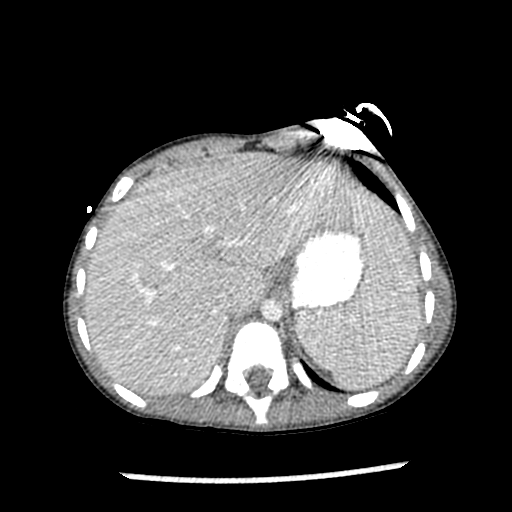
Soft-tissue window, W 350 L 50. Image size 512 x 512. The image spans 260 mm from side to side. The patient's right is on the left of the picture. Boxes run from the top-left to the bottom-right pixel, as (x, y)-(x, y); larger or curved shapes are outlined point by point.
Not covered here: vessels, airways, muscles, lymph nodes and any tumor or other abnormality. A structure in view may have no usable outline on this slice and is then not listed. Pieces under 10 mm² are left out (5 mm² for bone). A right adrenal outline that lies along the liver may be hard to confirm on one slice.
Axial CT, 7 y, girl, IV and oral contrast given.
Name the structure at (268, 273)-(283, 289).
Esophagus.
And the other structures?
- Liver: outline (251, 153) (285, 154) (342, 170) (371, 191) (384, 207) (385, 215) (364, 226) (335, 224) (302, 234) (283, 258) (262, 271) (263, 290) (259, 301) (227, 321) (210, 370) (189, 391) (161, 395) (116, 383) (104, 371) (94, 352) (85, 309) (88, 265) (106, 222) (129, 191) (166, 167) (193, 159)
- Spinal canal: (246, 368)-(270, 388)
- Stomach: outline (336, 226) (349, 226) (362, 234) (368, 253) (364, 281) (355, 297) (342, 307) (308, 308) (293, 313) (285, 286) (285, 271) (290, 256) (305, 234)
- Spleen: outline (387, 216) (395, 219) (413, 249) (419, 292) (419, 324) (411, 352) (400, 369) (377, 387) (355, 390) (333, 381) (308, 356) (296, 335) (293, 318) (305, 310) (339, 310) (358, 296) (369, 270) (366, 231)
- Left lung: outline (356, 163) (360, 164) (368, 170) (379, 181) (391, 197) (391, 202) (388, 202) (383, 197) (380, 196) (376, 191) (371, 189) (360, 178) (354, 167)
- Skeleton: (76, 269)-(85, 294); (77, 318)-(90, 349); (85, 227)-(97, 249); (112, 177)-(132, 201); (114, 384)-(145, 407); (192, 365)-(221, 397); outline (251, 322) (265, 323) (271, 327) (276, 332) (280, 342) (280, 351) (285, 362) (288, 384) (275, 393) (268, 387) (273, 370) (260, 363) (251, 365) (242, 371) (249, 388) (243, 395) (226, 388) (228, 365) (235, 338) (238, 332); outline (246, 396) (250, 396) (254, 399) (261, 399) (267, 396) (271, 398) (267, 409) (264, 413) (264, 417) (266, 420) (265, 422) (257, 422) (257, 416) (254, 410) (247, 402) (245, 398); (293, 363)-(310, 387); (348, 391)-(377, 406); (396, 194)-(415, 230); (405, 343)-(424, 373); (419, 252)-(431, 280); (425, 291)-(434, 322)
- Outer skin contour: outline (333, 116) (350, 116) (358, 122) (427, 220) (445, 254) (455, 288) (456, 317) (451, 338) (435, 365) (407, 394) (379, 413) (345, 425) (301, 433) (244, 435) (193, 429) (139, 417) (111, 402) (80, 367) (66, 334) (63, 315) (64, 284) (70, 258) (88, 218) (111, 183) (137, 158) (178, 138) (213, 132) (255, 133)